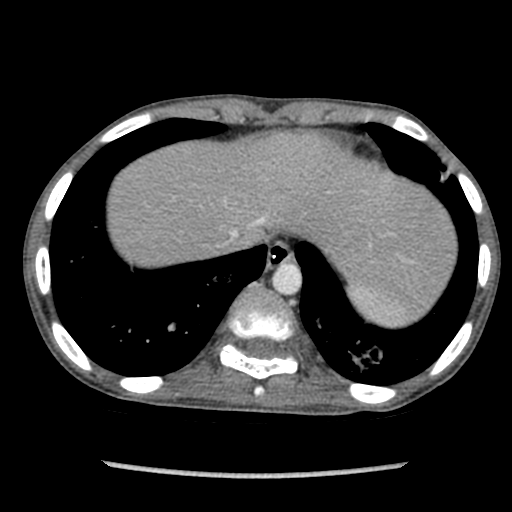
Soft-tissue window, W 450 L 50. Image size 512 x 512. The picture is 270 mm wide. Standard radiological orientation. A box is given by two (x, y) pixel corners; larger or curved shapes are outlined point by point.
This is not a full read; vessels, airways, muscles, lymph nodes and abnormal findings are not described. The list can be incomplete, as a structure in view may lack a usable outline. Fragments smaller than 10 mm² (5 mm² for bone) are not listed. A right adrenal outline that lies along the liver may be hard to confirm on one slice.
Axial CT image, 12 y, boy, IV contrast given.
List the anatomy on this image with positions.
Right lung at outline (171, 118) (215, 122) (224, 129) (154, 147) (128, 161) (111, 176) (103, 198) (103, 231) (111, 251) (132, 274) (137, 270) (155, 272) (213, 260) (257, 246) (265, 248) (265, 263) (259, 276) (236, 293) (204, 345) (184, 365) (160, 375) (124, 375) (89, 356) (58, 314) (50, 263) (52, 225) (72, 181) (95, 154) (135, 130) with a hole (172, 320) (178, 323) (178, 328) (169, 334) (165, 326). Liver at outline (273, 131) (299, 131) (317, 136) (366, 168) (394, 174) (416, 184) (440, 204) (455, 234) (455, 254) (439, 295) (422, 317) (415, 317) (408, 304) (378, 284) (366, 279) (349, 280) (321, 246) (296, 235) (269, 233) (251, 247) (160, 266) (140, 267) (119, 254) (108, 232) (106, 206) (114, 180) (126, 167) (151, 152) (174, 144) (228, 142). The spinal canal is at outline (258, 337) (267, 338) (272, 342) (274, 347) (273, 352) (270, 355) (266, 357) (256, 357) (250, 353) (248, 346) (252, 340). Esophagus at outline (275, 242) (284, 243) (289, 249) (289, 254) (284, 261) (271, 269) (268, 266) (268, 251) (270, 245). The left lung is at outline (370, 122) (382, 124) (418, 141) (438, 158) (437, 181) (444, 184) (451, 176) (456, 178) (471, 209) (477, 234) (475, 290) (459, 328) (424, 369) (385, 385) (363, 383) (343, 375) (320, 352) (300, 315) (304, 276) (296, 258) (297, 246) (305, 242) (321, 255) (362, 324) (397, 332) (436, 313) (434, 309) (458, 265) (460, 239) (452, 214) (442, 200) (425, 183) (395, 171) (388, 164) (380, 146) (365, 129) with a hole (375, 339) (384, 350) (384, 357) (379, 364) (360, 373) (347, 350) (358, 354). Heart at outline (341, 133) (356, 134) (371, 140) (379, 148) (379, 160) (371, 161) (364, 159) (346, 150) (340, 144) (339, 141) (339, 135). Spleen at outline (362, 281) (377, 287) (406, 306) (410, 312) (409, 319) (401, 325) (388, 326) (373, 322) (364, 317) (355, 307) (348, 293) (348, 290) (354, 284). Skeleton: outline (43, 247) (47, 251) (49, 262) (49, 287) (45, 293) (43, 293) (40, 289) (35, 269) (36, 255) (39, 249); outline (67, 173) (71, 174) (69, 184) (54, 213) (50, 218) (47, 218) (45, 215) (45, 209) (51, 191) (58, 181); outline (55, 323) (60, 325) (66, 331) (82, 351) (88, 361) (90, 367) (89, 369) (84, 369) (80, 367) (69, 358) (58, 345) (52, 329) (52, 326); outline (146, 114) (149, 115) (149, 121) (147, 123) (114, 139) (102, 141) (102, 137) (117, 125) (131, 118); outline (140, 377) (158, 377) (161, 379) (161, 383) (157, 388) (144, 393) (130, 391) (123, 387) (120, 383) (125, 378); outline (227, 345) (232, 346) (246, 357) (254, 357) (267, 360) (275, 357) (284, 360) (291, 358) (297, 366) (292, 373) (275, 373) (263, 378) (257, 378) (222, 363) (220, 353); outline (253, 312) (256, 312) (264, 317) (274, 315) (276, 319) (281, 319) (281, 322) (283, 324) (287, 322) (287, 327) (290, 332) (289, 334) (283, 339) (276, 339) (268, 335) (244, 336) (237, 334) (232, 326) (234, 320) (238, 320) (241, 323) (242, 327) (244, 329) (247, 329) (251, 323) (248, 320) (248, 315); outline (352, 384) (364, 384) (369, 386) (387, 388) (392, 390) (394, 394) (390, 398) (382, 402) (363, 402) (352, 395) (350, 391) (350, 387); outline (399, 116) (417, 124) (424, 131) (427, 137) (423, 140) (418, 139) (395, 128) (393, 125) (396, 121) (396, 118); outline (466, 323) (469, 323) (471, 325) (471, 331) (465, 345) (460, 352) (443, 369) (437, 373) (432, 374) (431, 372) (436, 363) (460, 329); outline (460, 174) (464, 175) (476, 189) (481, 201) (481, 210) (479, 212) (473, 209) (466, 197) (460, 183); outline (484, 244) (487, 246) (490, 253) (490, 268) (487, 279) (485, 283) (482, 285) (479, 282) (478, 278) (478, 265) (480, 247). Outer skin contour at outline (211, 94) (323, 97) (393, 106) (418, 119) (465, 167) (481, 190) (495, 226) (499, 244) (499, 277) (481, 335) (466, 361) (449, 379) (415, 401) (389, 411) (339, 416) (275, 415) (161, 407) (118, 399) (86, 385) (59, 363) (38, 329) (23, 276) (26, 230) (40, 195) (69, 159) (123, 116) (156, 102).